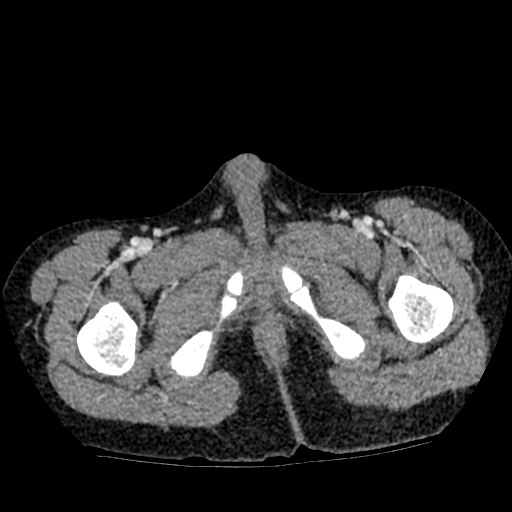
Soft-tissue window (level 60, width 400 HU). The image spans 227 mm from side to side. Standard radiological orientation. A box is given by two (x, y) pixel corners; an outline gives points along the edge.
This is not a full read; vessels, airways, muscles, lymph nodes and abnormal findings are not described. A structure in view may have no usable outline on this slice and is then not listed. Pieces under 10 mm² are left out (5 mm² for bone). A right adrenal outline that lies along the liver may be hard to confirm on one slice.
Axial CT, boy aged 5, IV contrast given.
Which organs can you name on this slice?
Right proximal femur and left proximal femur.
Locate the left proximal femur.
Outline (403, 274) (440, 288) (451, 297) (453, 314) (450, 321) (437, 335) (427, 341) (413, 341) (403, 335) (388, 306) (388, 299).
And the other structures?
Right proximal femur: outline (113, 301) (119, 303) (136, 323) (133, 364) (126, 372) (115, 375) (102, 373) (91, 367) (78, 351) (76, 341) (80, 328) (98, 312) (102, 305)
Other bones: (171, 331)-(211, 376); (221, 295)-(236, 317); (227, 272)-(242, 295); outline (284, 267) (288, 267) (299, 276) (302, 282) (301, 284) (307, 288) (315, 312) (320, 318) (337, 321) (361, 337) (364, 342) (364, 348) (357, 356) (353, 358) (344, 358) (340, 356) (333, 348) (318, 321) (290, 298) (292, 294) (286, 287) (282, 277) (282, 268)
Skin surface: outline (242, 155) (261, 158) (307, 185) (330, 192) (403, 186) (430, 186) (451, 192) (479, 211) (510, 245) (507, 298) (510, 303) (495, 343) (472, 390) (437, 432) (416, 441) (356, 453) (305, 451) (255, 462) (158, 459) (106, 451) (84, 442) (47, 402) (26, 367) (1, 300) (2, 284) (21, 254) (45, 233) (72, 222) (135, 218) (168, 210) (193, 195) (228, 161)